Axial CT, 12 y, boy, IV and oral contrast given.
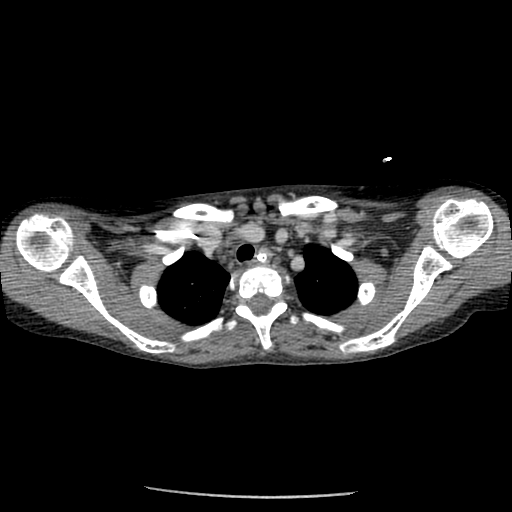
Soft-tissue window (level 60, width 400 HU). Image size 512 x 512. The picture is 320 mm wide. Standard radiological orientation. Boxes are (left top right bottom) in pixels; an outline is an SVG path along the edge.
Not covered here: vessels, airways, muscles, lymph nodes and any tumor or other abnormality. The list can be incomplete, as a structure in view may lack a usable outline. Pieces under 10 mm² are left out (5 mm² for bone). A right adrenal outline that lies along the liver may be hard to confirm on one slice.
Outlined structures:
- Spinal canal: (249 294 271 314)
- Right lung: outline M187 252H198L218 264L229 275L217 313L202 323H187L170 315L163 309L158 299V284L164 271Z; 14.8 cm²
- Left lung: outline M309 245L327 249L342 260L355 276L357 289L354 298L348 305L332 313H316L310 310L303 304L298 295L295 278L306 267L304 249Z; 12.0 cm²
- Esophagus: (254 247 272 263)
- Bones: (16 214 71 271); outline M79 256L83 257L90 267L96 283L98 295L109 315L130 330L145 338L170 344L173 347L172 351L165 350L150 352L141 349L107 320L80 291L73 286L60 281L61 274Z; (139 285 155 307); (162 246 184 265); (174 203 233 222); outline M219 318L222 319L220 327L212 330L206 336L188 341L183 339L182 337L188 332L200 328Z; (226 322 235 329); (230 280 233 288); outline M281 301L286 305V308L271 323L269 328V339L271 345L265 348L262 344L260 336L255 326L247 318L239 315L236 312V308L239 305H244L256 317H259L267 315L271 311L272 307Z; (239 266 282 298); (279 196 336 215); (284 276 289 282); (291 316 297 323); outline M304 314H311L323 318L325 320L341 326L342 329L338 332L327 328H321L313 322L305 319Z; (332 245 353 261); outline M428 246L447 261L451 267L441 271L433 279L429 291L410 311L395 331L393 341L388 345L375 349L355 351H350V349L356 344L349 343L342 350L340 348L342 344L377 332L404 309L413 286L415 265L423 249Z; (358 282 374 304); outline M450 199L457 201L472 199L478 203L483 202L491 215L492 230L489 236L471 253L462 257H455L444 248H441L434 237L433 220L436 211Z
- Skin surface: outline M438 178L474 182L493 191L505 204L510 213L511 229L510 296L498 309L473 315L440 339L384 357L324 365L255 364L191 368L27 331L12 321L1 298V222L21 205L38 198L90 196L156 200L285 184L358 186Z